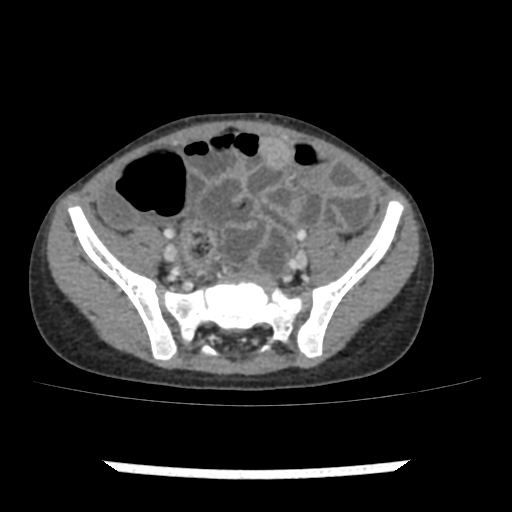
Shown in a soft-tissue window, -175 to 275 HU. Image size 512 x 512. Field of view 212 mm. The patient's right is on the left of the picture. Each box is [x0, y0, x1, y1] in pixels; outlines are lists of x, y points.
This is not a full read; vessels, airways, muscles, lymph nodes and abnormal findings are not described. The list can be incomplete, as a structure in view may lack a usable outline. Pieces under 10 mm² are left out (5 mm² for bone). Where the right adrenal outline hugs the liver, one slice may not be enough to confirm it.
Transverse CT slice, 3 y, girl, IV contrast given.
Anatomy:
- Small intestine: outline 230,131 286,136 330,150 343,159 372,191 376,199 373,216 363,228 354,232 342,232 329,226 300,229 295,236 295,250 288,268 281,277 231,263 222,251 219,232 203,218 189,214 192,176 183,147 188,141
- Large intestine: outline 160,145 177,148 185,157 189,171 189,193 184,214 178,219 163,217 166,222 164,225 138,222 126,230 112,227 98,211 100,192 107,186 117,195 112,182 119,168 142,150; [180, 218, 205, 240]
- Rectum: [182, 228, 220, 271]
- Bones: outline 75,206 81,209 98,239 122,265 155,284 161,316 175,345 175,352 168,359 157,359 154,356 148,332 136,307 118,284 89,257 82,247 69,213 69,209; outline 242,282 259,286 269,301 276,290 288,299 298,298 301,301 301,307 291,321 291,330 286,339 275,339 273,326 265,321 249,327 223,327 212,320 204,320 197,324 190,339 183,337 179,322 165,304 164,295 167,292 190,294 218,284; outline 393,201 398,202 403,208 389,246 379,260 338,302 325,329 321,353 313,357 307,356 298,345 298,333 310,316 313,304 312,292 316,288 339,279 356,262 372,242 382,224 389,203
- Skin surface: outline 228,113 272,113 310,124 367,157 392,176 415,202 431,244 431,290 412,343 386,368 359,379 310,388 262,392 187,390 123,381 85,371 58,355 42,336 30,304 29,264 38,230 54,202 85,174 150,132 187,117